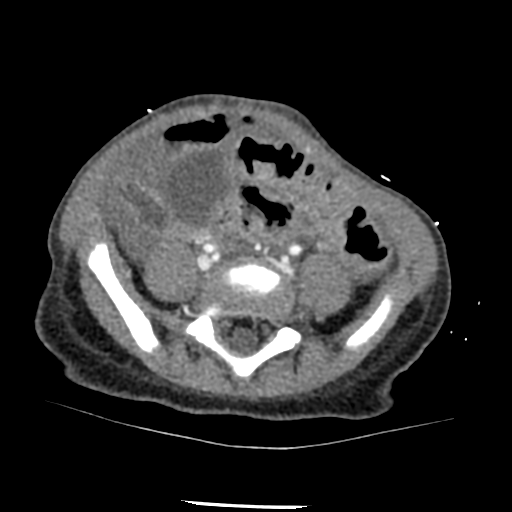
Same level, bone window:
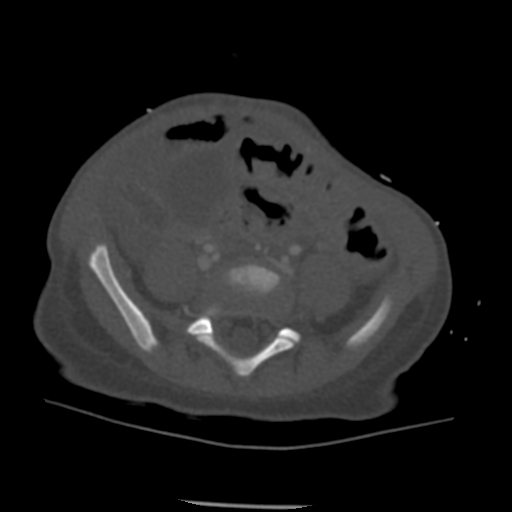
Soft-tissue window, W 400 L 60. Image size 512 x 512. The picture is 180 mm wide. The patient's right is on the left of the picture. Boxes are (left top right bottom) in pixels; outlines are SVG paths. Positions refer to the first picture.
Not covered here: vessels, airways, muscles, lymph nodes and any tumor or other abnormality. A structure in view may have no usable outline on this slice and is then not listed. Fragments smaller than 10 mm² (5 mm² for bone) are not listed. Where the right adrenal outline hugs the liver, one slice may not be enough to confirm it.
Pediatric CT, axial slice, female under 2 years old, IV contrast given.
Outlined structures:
Small intestine: outline M211 111L254 114L278 124L283 132L277 135L248 130L238 134L225 149L201 145L178 155L163 170L159 193L164 207L185 229L187 237L174 240L144 231L117 203L114 196L116 182L146 156L167 124Z; outline M325 168L330 169L344 183L361 194L364 198L351 203L335 218L332 224V242L326 240L317 232L301 206L318 186Z; 11.2 cm². The large intestine is at outline M247 133L287 140L316 160L321 169L311 193L301 201L290 200L304 220L303 229L277 245L229 239L219 234L214 226L215 216L231 202L235 184L239 181L232 172L230 149L239 137Z; outline M357 202L368 207L385 232L394 251V259L388 269L378 277L364 283L356 282L340 262L334 233L336 220Z; 14.6 cm². The urinary bladder is at outline M205 147H214L223 153L231 173L233 189L229 200L213 215L209 227L198 233L188 229L171 213L162 196V179L166 169L180 156Z; 5.5 cm². The bones are at outline M100 244L104 245L107 249L111 267L120 285L141 310L150 324L156 339L155 346L150 350L143 349L136 342L116 305L89 265L88 260L91 252Z; outline M209 310H213L211 324L214 338L218 344L232 356L244 358L257 353L283 328L294 330L299 338L293 346L269 357L249 374L240 375L220 354L199 341L187 330L192 322Z; (230 265 276 292); (348 299 390 346). Skin surface at outline M200 94L259 98L294 108L351 162L420 207L439 231L450 276L447 311L436 335L403 374L391 400L379 414L355 420L268 421L225 415H194L126 401L78 384L62 369L40 339L36 310L48 270L50 225L71 181L103 144L131 122L161 105Z.